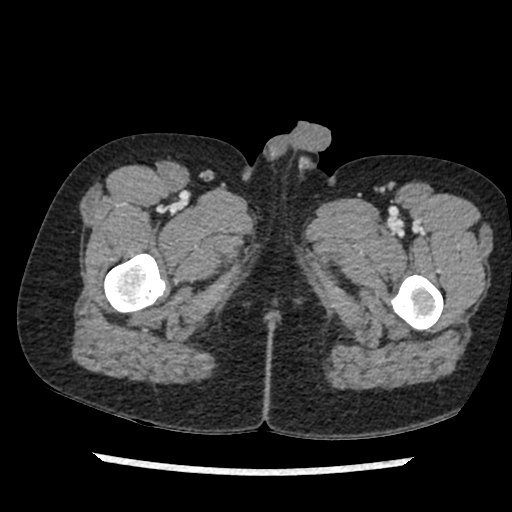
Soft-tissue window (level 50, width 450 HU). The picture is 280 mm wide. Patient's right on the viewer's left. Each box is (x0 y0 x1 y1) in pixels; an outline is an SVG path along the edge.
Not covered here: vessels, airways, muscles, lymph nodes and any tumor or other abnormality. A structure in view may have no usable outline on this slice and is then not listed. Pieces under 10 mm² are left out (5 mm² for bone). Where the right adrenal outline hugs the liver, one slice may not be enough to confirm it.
Axial CT image, 9 y, male, with intravenous contrast.
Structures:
Gonads: outline M281 135H286L288 137V146L285 151L273 160L268 156L266 145L270 139Z; (298 155 314 170); area 1.8 cm²
Upper right femur: outline M141 253L149 254L155 260L160 277L165 283V290L153 304L147 307L126 312L118 311L109 302L104 290L106 274L115 266Z; area 8.0 cm²
Upper left femur: outline M412 274H417L428 280L439 291L443 298V308L439 317L431 326L425 329H419L410 325L394 310L391 304V300L397 295L404 279Z; area 6.1 cm²
Body surface (skin): outline M303 123L316 124L326 131L328 141L322 160L329 168L369 156H427L471 168L500 191L510 213V298L487 363L456 412L425 427L363 439H308L265 429L233 434H199L164 429L90 407L56 392L37 375L24 355L18 336L20 285L46 212L62 183L81 160L108 142L144 133L213 138L251 156L276 136Z